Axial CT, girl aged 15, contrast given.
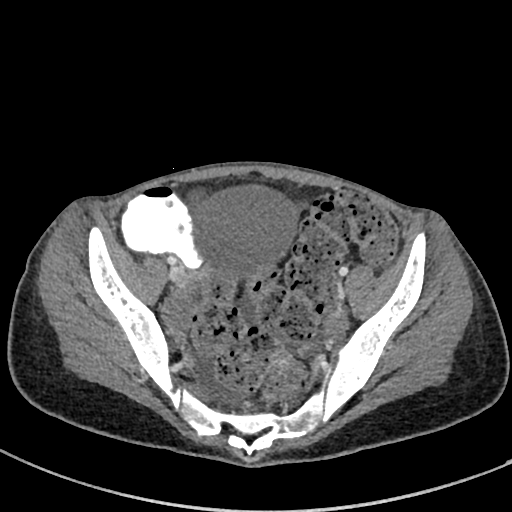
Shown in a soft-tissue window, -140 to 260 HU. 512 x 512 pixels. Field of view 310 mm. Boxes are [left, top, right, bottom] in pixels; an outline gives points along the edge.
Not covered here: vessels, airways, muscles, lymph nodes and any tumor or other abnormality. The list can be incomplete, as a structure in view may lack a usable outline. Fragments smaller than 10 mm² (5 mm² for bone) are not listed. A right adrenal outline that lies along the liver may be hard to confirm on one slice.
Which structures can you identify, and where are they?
Small intestine: outline 198,184 203,184 207,189 207,195 196,207 192,217 193,242 203,259 200,268 188,270 173,255 148,255 126,246 120,221 126,203 133,195 150,186 165,185 173,187 183,196 189,187
Gonad (ovary): [160, 294, 193, 330]
Large intestine: outline 335,188 364,194 390,213 399,234 397,252 387,265 374,266 360,259 355,243 349,244 347,258 336,273 335,303 320,334 322,351 311,358 312,371 303,391 296,397 273,403 259,403 241,397 226,388 207,369 192,345 190,326 198,299 198,278 211,270 230,275 256,275 269,268 282,268 290,256 300,223 310,212 311,201
Urinary bladder: outline 244,184 265,185 279,191 292,202 297,215 295,233 287,246 267,267 249,273 214,267 198,249 194,234 194,219 201,203 219,190
Bones: outline 94,227 101,232 120,279 154,315 160,327 167,346 167,366 172,386 170,391 174,394 179,390 180,394 177,407 141,365 122,326 93,286 88,248 89,235; outline 420,233 425,238 425,257 417,301 391,333 365,383 325,421 324,404 319,419 306,433 276,438 268,447 254,449 249,454 243,447 231,445 228,442 230,436 241,438 250,446 269,433 273,429 271,425 254,432 244,432 222,420 218,433 198,434 182,409 184,390 209,409 235,416 289,416 322,391 324,404 339,352 356,330 389,300 402,277 412,244
Skin surface: outline 232,161 277,162 326,172 404,204 438,214 481,273 510,344 510,381 497,400 481,413 429,435 334,459 258,468 237,467 131,445 80,429 30,403 10,375 6,354 8,327 14,294 28,257 53,220 80,198 111,194 196,166